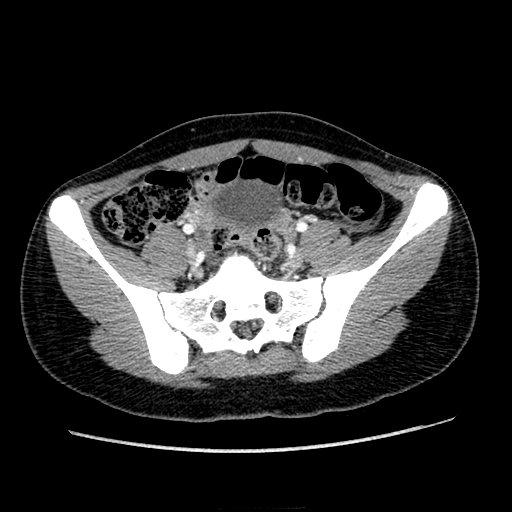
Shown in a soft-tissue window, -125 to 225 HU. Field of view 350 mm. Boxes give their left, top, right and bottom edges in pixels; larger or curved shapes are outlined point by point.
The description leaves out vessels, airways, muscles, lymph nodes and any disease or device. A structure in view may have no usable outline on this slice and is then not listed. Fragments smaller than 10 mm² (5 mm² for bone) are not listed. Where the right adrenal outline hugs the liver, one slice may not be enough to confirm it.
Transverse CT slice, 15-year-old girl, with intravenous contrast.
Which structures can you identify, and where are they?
- Small bowel: outline (234, 155) (241, 156) (236, 176) (232, 180) (216, 187) (210, 192) (205, 199) (201, 197) (195, 189) (195, 180) (202, 173) (212, 170) (222, 160)
- Large bowel: outline (157, 168) (177, 169) (188, 175) (192, 181) (191, 193) (199, 196) (199, 201) (192, 204) (176, 221) (160, 225) (142, 242) (133, 246) (127, 245) (105, 228) (101, 217) (102, 208) (115, 193) (137, 184) (148, 172); left=209, top=223, right=282, bottom=260; outline (255, 154) (320, 166) (332, 162) (352, 166) (381, 191) (384, 211) (380, 221) (367, 231) (347, 231) (341, 226) (345, 220) (335, 204) (327, 208) (293, 204) (276, 187) (265, 181) (241, 179) (238, 174) (243, 160)
- Bladder: outline (239, 181) (258, 182) (274, 188) (279, 196) (279, 211) (273, 217) (251, 227) (230, 225) (217, 220) (210, 211) (210, 196) (218, 188)
- Gonad: outline (202, 223) (205, 224) (207, 228) (208, 247) (210, 251) (218, 257) (218, 263) (214, 266) (208, 265) (205, 254) (198, 247) (196, 240) (196, 229)
- Bone: outline (425, 183) (437, 185) (445, 193) (445, 214) (408, 240) (381, 265) (351, 304) (337, 347) (313, 362) (304, 357) (302, 345) (308, 324) (325, 309) (323, 296) (317, 313) (295, 327) (290, 341) (272, 339) (264, 342) (257, 352) (253, 349) (245, 353) (232, 349) (205, 352) (195, 339) (181, 331) (188, 345) (186, 365) (176, 374) (160, 369) (150, 358) (141, 324) (126, 295) (97, 261) (49, 216) (53, 201) (68, 195) (77, 204) (85, 226) (104, 259) (127, 282) (158, 293) (191, 291) (212, 278) (224, 261) (234, 255) (246, 257) (263, 276) (273, 280) (299, 282) (321, 277) (322, 288) (327, 276) (366, 268) (383, 254) (400, 232) (418, 190) with a hole (267, 291) (275, 291) (282, 298) (282, 308) (277, 314) (271, 314) (264, 307) (263, 295) with a hole (217, 300) (226, 303) (226, 316) (221, 322) (209, 314) with a hole (255, 317) (260, 317) (264, 323) (252, 340) (239, 339) (229, 327) (235, 319)
- Body surface (skin): outline (268, 111) (304, 114) (333, 124) (428, 169) (453, 190) (471, 225) (479, 261) (477, 316) (469, 339) (456, 358) (436, 378) (406, 393) (359, 409) (297, 420) (264, 417) (194, 424) (136, 417) (119, 413) (52, 378) (28, 345) (20, 313) (24, 254) (34, 222) (48, 197) (72, 178) (184, 122) (219, 114)